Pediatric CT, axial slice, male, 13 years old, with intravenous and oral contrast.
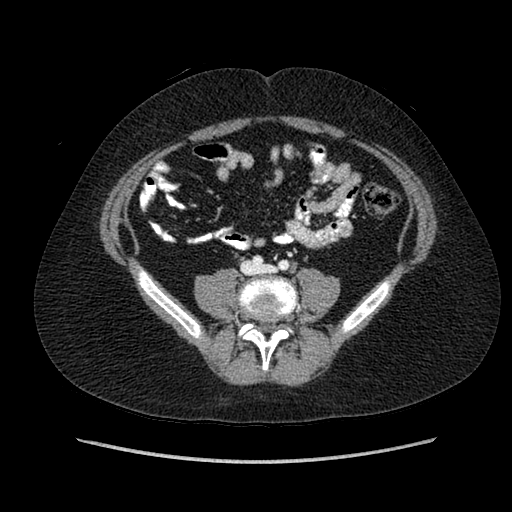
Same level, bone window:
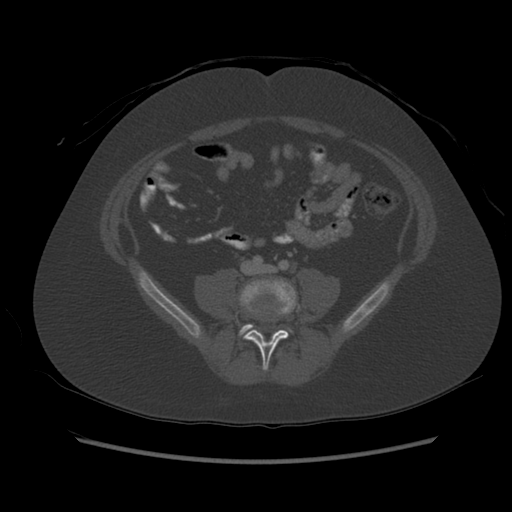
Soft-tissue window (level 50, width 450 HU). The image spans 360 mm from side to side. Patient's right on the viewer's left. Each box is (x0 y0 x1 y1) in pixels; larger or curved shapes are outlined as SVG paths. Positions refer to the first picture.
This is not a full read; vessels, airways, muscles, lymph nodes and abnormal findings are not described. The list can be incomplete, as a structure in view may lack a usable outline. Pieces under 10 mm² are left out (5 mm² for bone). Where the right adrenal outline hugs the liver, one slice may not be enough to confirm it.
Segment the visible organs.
Small bowel: outline M162 162H167L175 168L172 174H166L163 176L167 179L177 180L180 183L178 197L181 200H194L199 204V207L180 210L171 206L167 201L166 195L163 192L158 191L145 212L140 209L139 193L142 183L149 174Z; outline M151 220L157 222L163 228L172 233L175 238V242L173 243L157 236L148 225V223Z; outline M238 139L244 143L248 153L255 160V166L249 175H246L240 169H234L230 173L231 178L227 183H221L218 181L216 176L218 165L215 162L196 159L185 154L189 148L206 142L217 140L231 142Z; outline M232 223H234L239 228L249 234L259 237H265V243L260 247H255L247 253H240L219 241L199 242L191 245L186 243V240L189 237L212 233L222 229L227 224Z; outline M292 144L301 145L309 151L314 144H322L331 163L346 165L358 177L359 187L347 217L350 229L340 238L319 247L297 240L283 244L269 240L274 233L296 219L297 208L310 186L308 175L311 163L306 159L288 162L282 155L279 158L286 169L284 182L268 192L256 188V184L271 172L269 153L276 147Z
Large bowel: outline M365 182H375L387 186L399 193L403 198V201L395 209L385 215L371 217L367 213L361 193L362 185Z
Bone: outline M141 272H144L165 296L186 313L198 325L199 334L197 336L192 335L180 322L166 311L146 292L140 284Z; outline M246 324H250L255 330L263 336V338L266 341H269L272 335L278 330H285L287 332V336L279 340L273 349L267 367L265 369L262 367V355L258 346L253 341L244 338L240 333L242 327Z; outline M274 280L284 281L295 292V305L286 313H282L280 311L284 306V303L280 301L274 293L266 288L262 289L249 302L245 303L242 301V291L247 285L256 281L272 282Z; outline M384 283L387 284L388 289L382 300L355 326L348 330H345L344 322L367 298Z
Body surface (skin): outline M293 67L337 72L380 92L410 116L443 160L487 239L499 278V318L481 362L454 388L401 411L289 425L157 419L125 411L77 388L54 365L40 340L34 317V288L52 230L102 141L136 106L183 77L214 68H245L270 74Z